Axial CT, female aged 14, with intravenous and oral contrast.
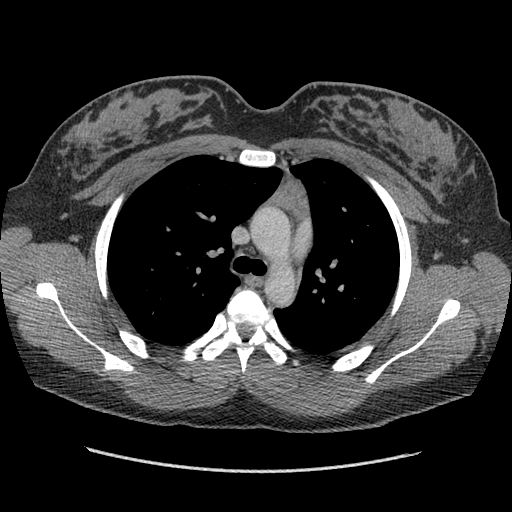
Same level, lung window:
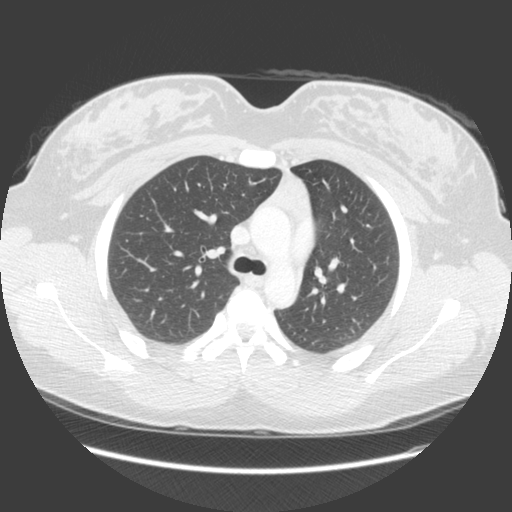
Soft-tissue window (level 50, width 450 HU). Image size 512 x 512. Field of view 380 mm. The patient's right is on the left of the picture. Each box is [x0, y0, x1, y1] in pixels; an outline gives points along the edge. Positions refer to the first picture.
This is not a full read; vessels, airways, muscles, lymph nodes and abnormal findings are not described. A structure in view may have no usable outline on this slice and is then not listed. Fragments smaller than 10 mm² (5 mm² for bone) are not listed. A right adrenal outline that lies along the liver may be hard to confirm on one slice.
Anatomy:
[{"structure": "spinal canal", "location": ["outline 244,323 252,325 254,327 254,330 250,336 243,338 239,334 237,327 239,324"]},
{"structure": "right lung", "location": ["outline 191,156 212,156 253,168 255,208 244,221 232,228 226,248 221,245 203,254 216,258 225,250 227,269 239,281 225,305 201,334 184,343 165,343 144,336 118,302 108,276 108,250 114,225 128,199 159,172 with a hole 196,209 207,215 214,213 216,220 210,224 195,214 with a hole 197,265 202,269 198,276 195,274"]},
{"structure": "left lung", "location": ["outline 318,159 344,166 372,190 387,211 399,254 395,288 383,312 359,338 326,353 314,353 295,345 283,333 274,314 275,310 287,308 295,301 304,266 314,247 314,221 308,191 291,168 with a hole 334,257 338,264 331,270 328,266 with a hole 316,267 326,278 324,284 313,272 with a hole 341,283 345,285 344,290 339,292 336,288"]},
{"structure": "thymus", "location": ["outline 289,178 297,181 301,185 307,196 308,203 302,214 278,207 270,203 275,193"]},
{"structure": "esophagus", "location": ["outline 249,274 262,277 262,284 258,287 253,287 246,284 244,277"]},
{"structure": "right breast", "location": ["outline 180,77 208,78 231,90 250,110 247,127 237,132 192,132 164,139 122,156 66,199 41,201 33,197 29,187 32,170 46,144 71,115 94,100 128,86"]},
{"structure": "left breast", "location": ["outline 315,85 345,85 393,92 442,116 470,139 485,162 492,184 491,208 471,218 447,215 435,207 418,186 377,155 354,143 332,137 296,135 286,120 288,106 303,90"]},
{"structure": "bones", "location": ["outline 45,282 50,283 56,289 57,298 61,308 64,311 63,312 65,316 72,325 94,345 79,335 69,325 62,315 59,306 53,300 49,298 42,298 37,294 37,285 39,283", "outline 118,198 121,198 121,201 113,220 107,245 105,262 106,294 104,296 100,289 96,272 96,240 104,219 112,205", "outline 97,346 121,360 127,362 132,367 131,371 125,371 121,369 106,369 106,359", "outline 121,331 125,331 141,339 144,344 144,349 147,356 142,357 131,351 121,338", "outline 244,290 250,290 259,297 268,310 269,316 274,320 281,336 290,347 289,349 279,343 264,327 265,321 263,323 254,323 246,319 233,323 242,344 230,341 213,359 205,360 202,357 202,352 214,341 222,339 228,330 226,328 204,345 193,349 192,351 196,356 195,359 186,359 187,348 208,332 219,314 225,318 227,323 233,321 227,311 228,305 234,296", "outline 249,347 252,347 253,349 246,360 245,369 242,371 237,349", "outline 247,149 272,152 274,155 274,161 271,165 267,166 242,163 240,161 240,155 244,150", "outline 256,326 261,327 266,338 264,341 258,344 250,344 249,341 257,329", "outline 266,343 273,344 285,354 286,358 282,363 278,364 273,359 265,349 264,345", "outline 365,346 369,346 371,350 368,355 358,365 343,371 337,371 334,369 333,366 343,356 351,352 357,351", "outline 449,299 453,299 459,302 460,307 455,316 447,320 444,320 440,323 415,349 391,361 380,372 374,381 370,383 366,380 369,374 387,361 397,354 411,348 419,342 437,321 441,309 446,301", "outline 371,180 380,185 388,193 397,206 405,224 410,245 410,276 404,296 394,313 392,312 392,310 400,280 400,246 396,228 390,213 377,193"]},
{"structure": "skin surface", "location": ["outline 180,75 217,78 258,108 276,106 312,82 377,86 400,92 435,108 473,139 490,167 499,209 510,225 511,281 493,349 469,393 378,427 333,433 292,433 273,429 215,429 143,423 84,407 35,383 18,349 1,294 1,218 8,196 29,173 51,134 82,106 133,82"]}]